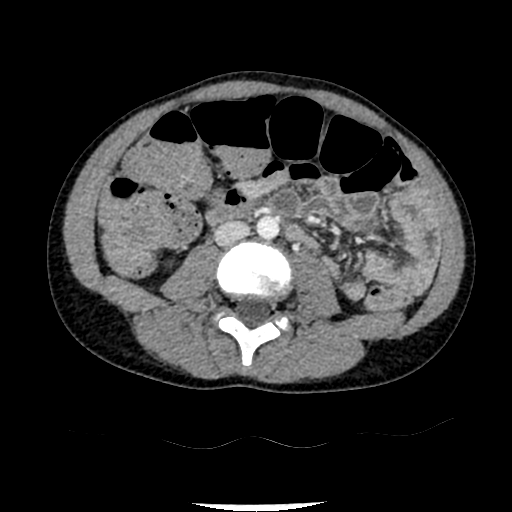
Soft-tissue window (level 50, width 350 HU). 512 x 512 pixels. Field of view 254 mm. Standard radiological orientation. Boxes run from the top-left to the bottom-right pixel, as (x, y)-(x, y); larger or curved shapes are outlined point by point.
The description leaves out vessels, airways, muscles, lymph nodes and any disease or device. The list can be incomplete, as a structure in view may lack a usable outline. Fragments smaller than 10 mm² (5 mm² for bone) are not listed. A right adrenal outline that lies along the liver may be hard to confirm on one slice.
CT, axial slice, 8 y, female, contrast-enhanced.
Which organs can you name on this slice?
Large intestine, right kidney and small intestine.
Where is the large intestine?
Outline (267, 93) (272, 94) (276, 102) (287, 95) (313, 98) (327, 115) (336, 112) (376, 128) (383, 143) (364, 165) (346, 174) (328, 173) (315, 160) (285, 160) (272, 152) (259, 173) (238, 179) (229, 179) (220, 160) (203, 144) (201, 149) (209, 160) (214, 180) (207, 194) (193, 202) (203, 218) (199, 236) (185, 249) (163, 249) (157, 268) (144, 279) (132, 281) (112, 271) (100, 249) (98, 203) (104, 180) (119, 169) (125, 151) (168, 110) (179, 109) (187, 114) (191, 106) (200, 102); (362, 284)-(415, 311).
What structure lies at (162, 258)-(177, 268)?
Right kidney.
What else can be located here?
Small intestine: outline (387, 132) (400, 141) (419, 169) (439, 221) (439, 259) (429, 287) (421, 297) (402, 287) (373, 279) (367, 284) (363, 296) (353, 301) (341, 292) (326, 265) (311, 250) (296, 239) (289, 241) (285, 238) (289, 226) (299, 226) (320, 243) (341, 275) (351, 281) (362, 270) (369, 248) (400, 258) (396, 238) (385, 225) (357, 233) (348, 231) (321, 213) (312, 212) (301, 217) (273, 215) (264, 205) (256, 207) (248, 219) (207, 225) (202, 201) (213, 189) (257, 176) (273, 159) (314, 162) (328, 174) (345, 176) (362, 168) (376, 155)
Skeleton: outline (248, 242) (276, 249) (288, 263) (289, 279) (273, 293) (237, 293) (227, 291) (220, 285) (217, 271) (222, 258) (235, 246); outline (224, 317) (235, 318) (249, 331) (254, 330) (268, 322) (271, 322) (279, 331) (279, 335) (257, 346) (252, 353) (251, 362) (249, 365) (245, 365) (242, 362) (242, 351) (238, 341) (233, 335) (229, 332) (224, 331) (219, 326) (219, 321)
Outer skin contour: outline (239, 71) (268, 71) (316, 78) (361, 95) (420, 139) (439, 159) (457, 186) (473, 231) (475, 267) (471, 292) (447, 342) (415, 371) (381, 385) (322, 393) (280, 393) (241, 387) (194, 389) (150, 379) (104, 361) (80, 344) (62, 322) (48, 281) (47, 239) (56, 198) (77, 158) (102, 131) (134, 108) (207, 78)